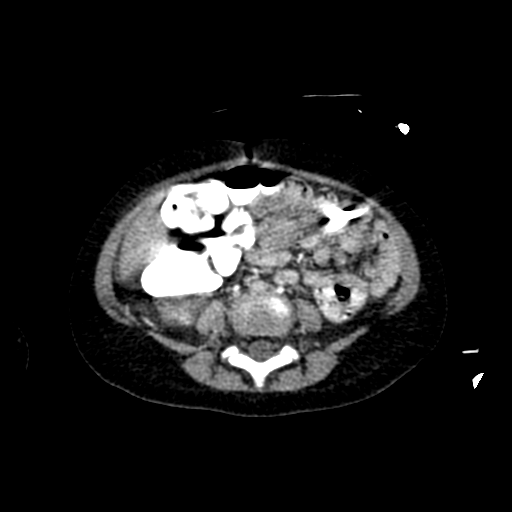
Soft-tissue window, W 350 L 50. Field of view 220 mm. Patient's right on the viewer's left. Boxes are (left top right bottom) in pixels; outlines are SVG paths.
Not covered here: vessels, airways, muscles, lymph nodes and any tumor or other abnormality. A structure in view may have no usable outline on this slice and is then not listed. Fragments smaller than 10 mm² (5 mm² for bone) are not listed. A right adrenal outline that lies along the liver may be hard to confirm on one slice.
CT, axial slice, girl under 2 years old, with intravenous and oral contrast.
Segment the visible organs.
| Organ or tissue | Where |
|---|---|
| Liver | outline M160 194L163 195V198L158 209L159 220L162 226L159 241L151 257L134 277L129 282L121 284L117 276V259L124 233L137 215Z; area 4.3 cm² |
| Small bowel | outline M288 175L365 202L382 216L391 229L400 261L399 278L393 288L377 299L370 295L369 283L350 270L321 273L309 287L302 283L279 285L272 280L275 273L272 266H249L245 263L249 248L258 238L250 205L259 197L277 194L286 185Z; area 22.8 cm² |
| Large bowel | outline M244 163L273 168L283 175L285 184L276 193L260 195L249 204L256 237L233 274L223 285L208 293L173 297L147 294L140 286L139 276L156 253L162 238L164 225L160 211L169 189Z; outline M331 273L353 274L365 281L369 288L367 302L360 312L351 320L339 325L333 324L323 317L314 302L311 291L312 284L318 277Z; area 25.8 cm² |
| Right kidney | outline M181 299H192L197 304L199 311L194 322L190 326L184 328H174L164 324L160 318V311L162 307L169 302Z; area 1.8 cm² |
| Bone | outline M233 346L237 349L240 354L247 356L256 362H264L278 355L285 346H288L294 350L297 356L288 363H285L269 371L263 377L261 385L259 386L249 371L242 367L232 364L228 360V356L224 357L222 355L228 348Z; (266 298 287 313) |
| Body surface (skin) | outline M270 138L306 142L355 162L398 193L420 217L439 253L447 294L445 324L433 350L408 373L370 398L342 407L281 416H238L162 405L133 396L106 382L80 354L68 313V290L74 262L98 213L132 175L173 148L208 139L252 142Z |